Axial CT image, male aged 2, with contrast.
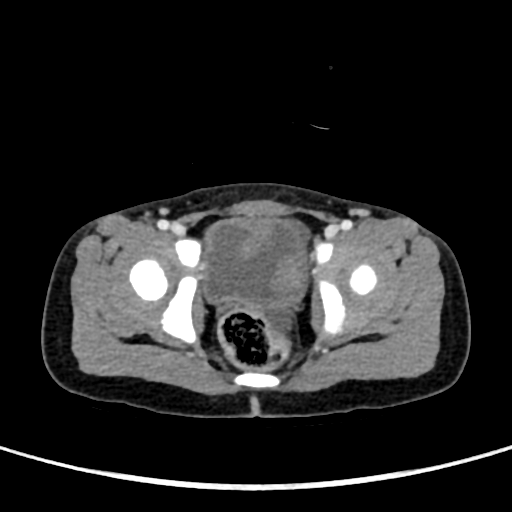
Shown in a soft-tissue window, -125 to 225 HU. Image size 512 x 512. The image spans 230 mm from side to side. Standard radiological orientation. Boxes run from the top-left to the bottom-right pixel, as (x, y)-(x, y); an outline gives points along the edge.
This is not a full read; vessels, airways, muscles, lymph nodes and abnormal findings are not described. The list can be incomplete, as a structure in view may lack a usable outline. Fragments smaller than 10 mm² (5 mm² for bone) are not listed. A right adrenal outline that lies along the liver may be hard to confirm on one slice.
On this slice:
Large bowel: outline (262, 218) (272, 219) (272, 227) (270, 233) (265, 242) (258, 250) (251, 255) (246, 255) (243, 252) (244, 243) (251, 235) (254, 229) (254, 222); (270, 256)-(306, 292); area 3.2 cm²
Bladder: outline (227, 218) (252, 220) (251, 231) (241, 247) (246, 257) (261, 250) (277, 220) (291, 222) (299, 229) (305, 247) (307, 277) (296, 259) (289, 254) (275, 261) (269, 276) (269, 286) (275, 292) (288, 293) (304, 288) (299, 299) (211, 302) (205, 298) (206, 232) (213, 223); area 12.7 cm²
Rectum: outline (233, 308) (249, 308) (259, 312) (272, 328) (288, 339) (289, 351) (277, 366) (267, 370) (252, 371) (242, 369) (230, 361) (218, 337) (218, 325) (222, 315); area 6.8 cm²
Head of the right femur: (130, 260)-(166, 299); area 2.3 cm²
Head of the left femur: (350, 265)-(376, 293); area 1.2 cm²
Remaining bones: (162, 277)-(196, 342); (175, 240)-(199, 266); (235, 373)-(278, 387); (317, 244)-(332, 262); (320, 281)-(344, 332)
Body surface (skin): outline (244, 182) (288, 184) (382, 206) (413, 219) (439, 237) (459, 265) (470, 313) (469, 351) (454, 383) (433, 396) (394, 407) (273, 420) (165, 415) (89, 399) (58, 384) (43, 358) (41, 324) (52, 270) (68, 239) (86, 223) (117, 210) (199, 188)